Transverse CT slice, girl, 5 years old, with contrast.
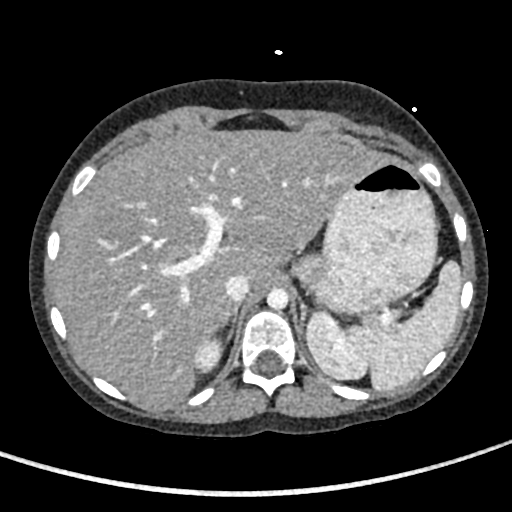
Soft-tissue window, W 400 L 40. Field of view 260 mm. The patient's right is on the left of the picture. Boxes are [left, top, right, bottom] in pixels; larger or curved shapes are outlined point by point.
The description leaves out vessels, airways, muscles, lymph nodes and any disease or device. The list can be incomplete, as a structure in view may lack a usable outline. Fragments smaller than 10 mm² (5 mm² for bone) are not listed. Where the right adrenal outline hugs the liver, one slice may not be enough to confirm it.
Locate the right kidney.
At [193, 338, 224, 372].
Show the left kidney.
Outline 317,311 326,311 330,314 342,330 345,346 366,362 367,368 361,377 349,380 334,379 320,367 309,349 306,338 306,328 310,316.
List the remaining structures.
Liver: outline 208,131 312,134 395,156 409,162 413,170 387,161 354,179 307,244 281,267 256,278 250,291 233,303 229,322 216,334 196,343 192,351 194,382 187,397 176,404 153,406 112,385 73,340 58,307 57,256 68,222 100,168 146,142
Right adrenal gland: outline 235,304 237,305 236,320 231,336 228,342 226,343 225,342 235,314
Spinal canal: [255, 351, 282, 377]
Pancreas: [290, 254, 329, 286]; [363, 312, 396, 330]
Left adrenal gland: [298, 298, 307, 327]
Stomach: outline 388,163 397,164 416,177 433,203 437,250 431,270 418,286 380,307 358,313 326,309 316,303 315,287 331,270 329,259 321,251 328,219 356,180
Spleen: outline 450,261 457,264 461,283 457,312 444,344 407,383 388,389 375,389 368,361 348,347 344,339 345,330 355,325 381,332 396,332 422,308 437,285 442,268
Skeleton: [48, 232, 59, 259]; [51, 308, 65, 337]; [72, 167, 94, 194]; [94, 378, 124, 399]; [189, 388, 213, 405]; outline 261,312 271,312 284,320 294,343 291,363 294,380 291,383 281,383 270,394 261,386 243,380 245,366 242,344 245,329 248,322 with a hole 268,347 275,350 287,363 287,370 282,375 269,380 253,374 249,369 256,355; [332, 385, 368, 399]; [419, 163, 439, 185]; [423, 352, 444, 374]; [454, 215, 465, 240]; [461, 282, 472, 307]
Outer skin contour: outline 204,79 330,79 360,83 385,94 410,112 441,148 469,193 481,224 487,253 487,297 479,330 466,358 450,381 428,401 394,417 334,433 307,436 261,433 242,439 202,439 166,435 108,417 81,398 62,376 36,325 29,293 30,245 46,195 75,148 111,112 154,90